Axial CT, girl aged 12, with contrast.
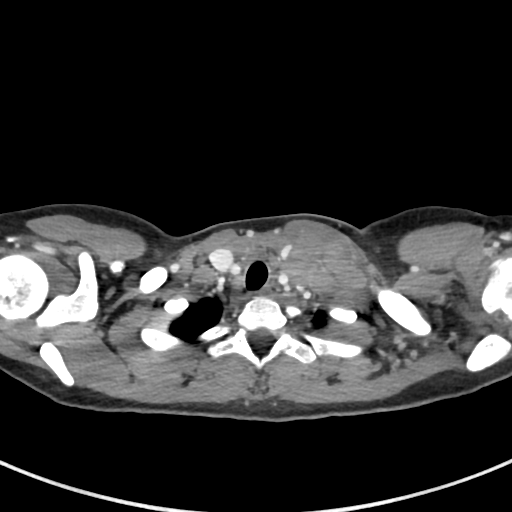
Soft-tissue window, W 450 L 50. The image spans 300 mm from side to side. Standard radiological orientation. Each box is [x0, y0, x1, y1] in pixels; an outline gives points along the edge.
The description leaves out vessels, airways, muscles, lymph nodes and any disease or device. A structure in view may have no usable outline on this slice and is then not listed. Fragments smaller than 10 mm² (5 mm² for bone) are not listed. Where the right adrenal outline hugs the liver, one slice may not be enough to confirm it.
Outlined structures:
Right lung: [170, 298, 221, 341]; about 4.8 cm² on this slice. Spinal canal at [248, 331, 273, 350]. The esophagus is at [262, 282, 281, 297]. The left lung is at [314, 312, 323, 324]. Skeleton: outline 11,255 23,255 38,265 45,274 48,287 43,302 38,309 24,318 9,320 1,314 0,309 0,265 1,259; outline 82,252 86,252 93,263 97,284 97,309 95,315 83,322 66,321 55,326 39,327 36,319 51,301 58,295 69,296 77,289 81,277 78,257; outline 46,342 50,342 59,352 67,370 73,378 72,384 68,385 64,383 40,355 40,348; [139, 267, 166, 293]; [141, 328, 178, 351]; [164, 297, 188, 314]; [201, 326, 228, 339]; outline 241,328 245,331 244,335 252,353 260,362 270,353 274,344 283,333 288,334 309,347 314,353 316,352 306,336 357,346 360,348 360,351 351,357 317,353 312,361 304,363 281,349 259,367 245,356 236,352 214,356 209,351 211,347 233,337; [238, 298, 286, 330]; [286, 306, 299, 316]; [330, 307, 356, 323]; outline 381,290 391,290 407,299 416,308 421,317 429,325 430,330 426,334 419,335 393,319 380,304 378,294; outline 493,334 503,338 509,343 510,347 507,352 498,360 481,369 469,369 466,364 475,347 484,338; [482, 258, 511, 319]. Outer skin contour at outline 50,204 106,206 143,218 173,234 186,234 233,220 295,213 320,214 355,225 368,224 422,206 462,208 493,215 510,214 510,378 466,395 408,409 284,422 104,412 58,403 0,369 0,215 1,212.